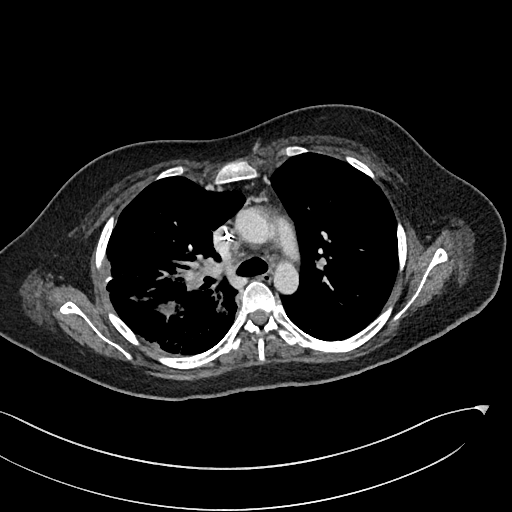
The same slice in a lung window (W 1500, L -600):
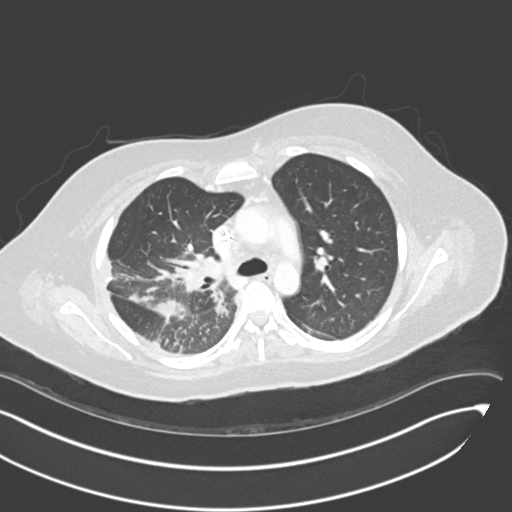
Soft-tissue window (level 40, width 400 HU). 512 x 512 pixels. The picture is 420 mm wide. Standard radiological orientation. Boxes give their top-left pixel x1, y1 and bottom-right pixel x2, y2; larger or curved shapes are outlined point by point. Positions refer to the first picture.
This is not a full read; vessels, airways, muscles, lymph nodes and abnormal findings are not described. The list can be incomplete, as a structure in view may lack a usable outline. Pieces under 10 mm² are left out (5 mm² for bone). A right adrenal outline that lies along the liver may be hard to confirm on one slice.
Pediatric CT, axial slice, 15-year-old boy, with contrast.
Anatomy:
Right lung: outline [170, 176, 184, 176, 211, 191, 238, 188, 245, 196, 238, 211, 212, 234, 213, 247, 219, 258, 198, 255, 187, 262, 185, 268, 176, 271, 190, 290, 198, 288, 208, 276, 225, 276, 237, 292, 235, 316, 226, 333, 205, 351, 189, 355, 171, 353, 136, 334, 119, 317, 106, 289, 112, 278, 106, 248, 120, 212, 147, 185]
Thymus: outline [256, 180, 259, 180, 266, 184, 273, 192, 273, 197, 268, 199, 259, 199, 249, 196, 249, 186, 252, 182]
Spinal canal: outline [257, 309, 263, 310, 267, 315, 266, 320, 262, 324, 257, 324, 252, 319, 252, 313]
Esophagus: x1=261 y1=274 x2=271 y2=283
Left lung: outline [307, 152, 340, 160, 368, 176, 383, 193, 395, 218, 397, 272, 391, 290, 379, 312, 362, 329, 343, 339, 320, 339, 307, 333, 286, 314, 282, 302, 284, 296, 291, 296, 300, 286, 302, 254, 296, 224, 272, 186, 271, 178, 287, 160] with a hole [322, 229, 328, 233, 331, 243, 319, 234] with a hole [319, 247, 324, 249, 326, 258, 328, 255, 332, 257, 323, 272, 313, 262] with a hole [324, 274, 334, 287, 333, 291, 321, 282]
Bones: outline [68, 301, 76, 305, 91, 324, 106, 339, 118, 345, 126, 352, 130, 356, 129, 358, 115, 346, 101, 338, 82, 316, 77, 313, 62, 313, 60, 311, 60, 308]; outline [110, 219, 113, 220, 112, 228, 107, 240, 103, 257, 98, 266, 96, 264, 96, 250, 104, 227]; outline [110, 314, 114, 315, 123, 322, 132, 332, 137, 341, 136, 344, 132, 343, 118, 331, 109, 318]; x1=158 y1=168 x2=181 y2=177; outline [253, 282, 259, 282, 268, 289, 275, 304, 282, 307, 285, 315, 296, 327, 313, 338, 325, 342, 347, 340, 365, 329, 389, 309, 390, 312, 383, 325, 366, 341, 348, 351, 330, 352, 305, 347, 298, 341, 288, 343, 281, 336, 280, 331, 287, 332, 285, 335, 287, 338, 293, 335, 275, 317, 273, 320, 277, 327, 266, 331, 264, 327, 270, 316, 274, 316, 273, 311, 258, 308, 245, 315, 233, 339, 234, 342, 239, 340, 236, 348, 231, 348, 212, 360, 189, 368, 172, 367, 160, 360, 161, 358, 191, 357, 215, 346, 237, 319, 242, 310, 243, 293]; outline [240, 162, 245, 162, 250, 166, 254, 170, 255, 174, 252, 177, 246, 177, 242, 179, 224, 181, 220, 183, 215, 182, 216, 176, 222, 169, 232, 164, 236, 165]; x1=244 y1=320 x2=258 y2=332; x1=258 y1=339 x2=263 y2=359; x1=287 y1=147 x2=306 y2=154; outline [347, 158, 353, 158, 361, 162, 370, 170, 373, 175, 371, 176, 354, 166, 348, 161]; outline [439, 248, 441, 248, 446, 253, 446, 260, 437, 263, 430, 269, 416, 296, 403, 312, 395, 319, 395, 317, 415, 295, 434, 254]; outline [398, 226, 400, 226, 403, 230, 406, 243, 406, 255, 402, 267, 400, 264, 398, 247]
Skin surface: outline [324, 104, 359, 106, 390, 118, 436, 161, 479, 190, 492, 203, 505, 231, 505, 253, 495, 294, 478, 313, 397, 359, 348, 377, 314, 385, 274, 387, 177, 401, 139, 397, 105, 387, 0, 336, 0, 250, 25, 230, 66, 181, 86, 164, 129, 144, 221, 138, 293, 110]